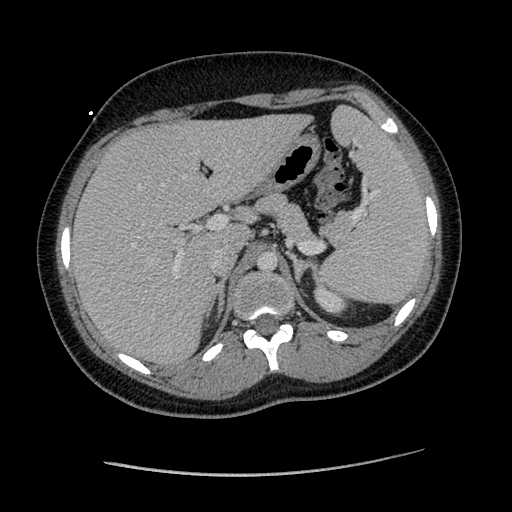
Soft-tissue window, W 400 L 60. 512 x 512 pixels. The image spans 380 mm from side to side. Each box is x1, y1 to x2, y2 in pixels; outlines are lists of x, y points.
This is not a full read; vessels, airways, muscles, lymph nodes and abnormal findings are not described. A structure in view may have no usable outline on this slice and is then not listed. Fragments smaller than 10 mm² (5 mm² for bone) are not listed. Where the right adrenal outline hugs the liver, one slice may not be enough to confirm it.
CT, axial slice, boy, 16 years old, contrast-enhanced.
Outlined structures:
Liver: outline [276, 114, 313, 116, 237, 204, 237, 211, 249, 228, 250, 237, 235, 256, 229, 271, 213, 281, 194, 351, 185, 359, 174, 362, 148, 361, 126, 353, 102, 332, 89, 315, 74, 272, 76, 215, 101, 156, 118, 138, 143, 126, 174, 121, 243, 120]; area 196.8 cm²
Right adrenal: outline [221, 278, 225, 280, 223, 287, 223, 307, 221, 317, 218, 320, 219, 297, 217, 295, 213, 301, 208, 319, 206, 321, 205, 315, 212, 291, 217, 281]; area 2.2 cm²
Stomach: outline [303, 134, 313, 134, 317, 136, 320, 146, 319, 154, 309, 171, 299, 181, 284, 189, 255, 197, 256, 190, 262, 180]; area 10.8 cm²
Vertebral canal: outline [265, 315, 270, 315, 274, 317, 277, 323, 275, 330, 269, 334, 262, 334, 256, 329, 257, 320]
Pancreas: outline [288, 204, 296, 204, 299, 206, 308, 228, 317, 237, 314, 240, 304, 239, 298, 242, 291, 242, 284, 235, 276, 219, 276, 213]; area 5.5 cm²
Large bowel: outline [322, 130, 325, 130, 331, 135, 339, 145, 345, 176, 350, 180, 349, 197, 339, 203, 332, 217, 325, 223, 318, 218, 317, 191, 314, 185, 314, 180, 325, 165]; area 11.2 cm²
Left kidney: outline [319, 288, 326, 289, 336, 294, 345, 303, 345, 305, 338, 310, 328, 311, 316, 300, 315, 296]; area 2.6 cm²
Spleen: outline [342, 105, 364, 115, 391, 141, 405, 161, 423, 203, 427, 227, 425, 256, 413, 285, 395, 303, 343, 295, 326, 285, 319, 275, 324, 263, 363, 221, 370, 208, 364, 190, 364, 170, 352, 159, 352, 148, 341, 144, 334, 136, 332, 117]; area 68.3 cm²
Bone: outline [66, 228, 69, 232, 70, 243, 70, 258, 67, 266, 63, 262, 61, 252, 62, 234]; outline [120, 354, 124, 354, 136, 359, 149, 370, 149, 373, 143, 373, 130, 367, 120, 359]; outline [219, 343, 222, 345, 221, 349, 210, 360, 204, 360, 203, 355, 210, 348]; outline [285, 324, 291, 326, 292, 334, 286, 342, 282, 342, 278, 346, 276, 350, 277, 369, 271, 369, 265, 353, 259, 348, 249, 348, 244, 341, 243, 335, 248, 330, 253, 330, 257, 336, 262, 337, 269, 342, 272, 337, 279, 331, 280, 326]; x1=251 y1=307 x2=274 y2=318; x1=327 y1=330 x2=346 y2=341; x1=381 y1=118 x2=397 y2=132; outline [412, 299, 414, 300, 413, 307, 405, 318, 396, 325, 395, 318, 398, 312, 406, 303]; outline [427, 198, 429, 198, 432, 201, 437, 215, 436, 229, 433, 233, 430, 230, 430, 226, 427, 219]
Body surface (skin): outline [261, 50, 314, 54, 349, 64, 377, 82, 429, 133, 451, 174, 461, 216, 461, 255, 451, 301, 437, 335, 425, 352, 404, 370, 366, 389, 328, 399, 288, 401, 252, 413, 217, 419, 175, 417, 144, 411, 113, 397, 92, 382, 72, 359, 56, 331, 40, 284, 36, 259, 44, 206, 58, 173, 93, 116, 125, 83, 148, 70, 184, 58]